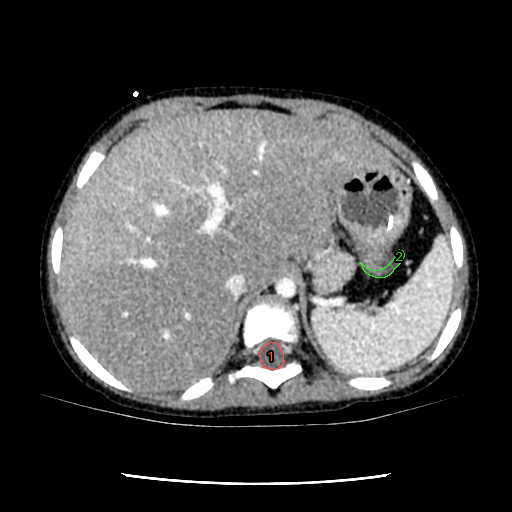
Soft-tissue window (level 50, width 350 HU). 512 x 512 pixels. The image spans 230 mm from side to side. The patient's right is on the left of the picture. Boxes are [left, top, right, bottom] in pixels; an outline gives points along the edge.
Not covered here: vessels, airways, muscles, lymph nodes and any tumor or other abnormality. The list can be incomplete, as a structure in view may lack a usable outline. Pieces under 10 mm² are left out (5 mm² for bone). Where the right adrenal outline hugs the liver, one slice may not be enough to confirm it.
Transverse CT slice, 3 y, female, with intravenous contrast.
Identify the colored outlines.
1: vertebral canal
2: large bowel
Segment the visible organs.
- Vertebral canal: outline 269,342 276,342 279,345 283,354 283,364 276,369 270,369 266,367 265,368 261,364 259,355 260,349
- Liver: outline 223,109 284,114 347,128 374,142 389,158 386,163 354,169 338,182 334,192 333,234 323,249 295,258 248,290 248,277 244,273 233,273 226,278 224,285 236,298 237,307 229,343 214,369 186,387 168,391 139,389 105,369 74,337 64,321 58,298 58,281 66,220 85,184 111,150 130,132 160,120; area 115.2 cm²
- Spleen: outline 439,233 445,236 451,252 453,281 446,318 430,345 407,363 383,372 355,373 334,364 316,338 311,323 312,309 331,307 376,315 414,274; area 19.8 cm²
- Stomach: outline 386,164 399,170 405,183 411,187 411,211 388,262 380,267 371,267 361,258 338,219 336,190 350,173; area 11.7 cm²
- Pancreas: outline 334,250 351,253 356,260 356,269 351,278 338,292 329,295 320,295 313,288 313,270 315,265 320,260; area 3.1 cm²
- Large bowel: outline 399,249 402,250 404,253 403,259 389,275 385,277 375,277 369,275 363,270 360,262 371,270 379,270 385,267 393,259 396,251
- Bone: [51, 228, 62, 272]; outline 71,338 74,338 86,349 97,362 116,380 120,382 126,389 120,389 110,385 93,373 79,358 72,346; [77, 151, 104, 187]; [182, 378, 212, 399]; outline 292,363 298,364 301,370 297,374 284,380 274,388 255,378 247,376 235,376 237,372 246,366 256,366 272,371 284,368; outline 262,304 268,305 271,308 276,306 281,309 282,308 285,312 289,313 293,323 292,329 290,329 287,333 295,335 291,341 268,336 250,347 246,344 244,333 248,312 255,306; [350, 377, 389, 390]; [414, 163, 437, 199]; outline 458,309 461,314 460,321 455,333 443,350 432,359 432,354 436,348 450,316 453,312; [450, 228, 463, 266]
- Body surface (skin): outline 204,86 285,88 349,98 392,119 427,154 465,216 475,247 478,271 477,305 470,331 455,359 436,380 406,397 327,413 190,419 122,407 88,387 70,370 49,333 40,294 42,237 54,197 84,144 117,110 153,93